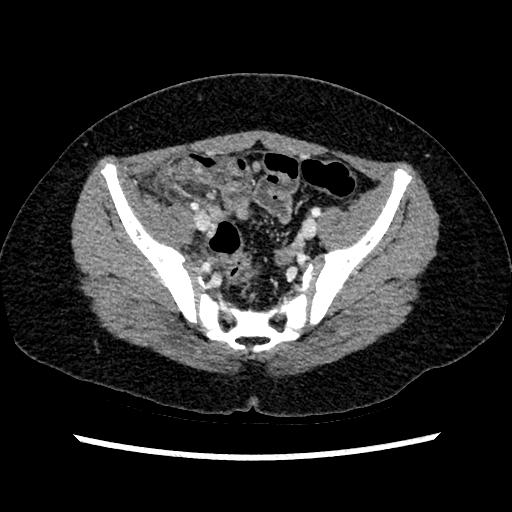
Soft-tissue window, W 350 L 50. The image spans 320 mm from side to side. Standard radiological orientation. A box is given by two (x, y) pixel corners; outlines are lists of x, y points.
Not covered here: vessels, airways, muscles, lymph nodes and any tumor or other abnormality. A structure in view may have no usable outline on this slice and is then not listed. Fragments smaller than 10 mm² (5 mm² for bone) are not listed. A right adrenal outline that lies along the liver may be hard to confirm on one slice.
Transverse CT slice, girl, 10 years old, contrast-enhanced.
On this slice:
Small intestine: outline (267, 150) (275, 150) (298, 160) (298, 188) (292, 195) (293, 212) (285, 225) (257, 203) (249, 206) (244, 221) (236, 219) (222, 202) (219, 189) (193, 178) (196, 167) (184, 155) (193, 152) (218, 157) (242, 156) (258, 181) (264, 172) (261, 158); 20.0 cm²
Large intestine: (177, 159)-(195, 174); outline (223, 219) (231, 220) (236, 224) (243, 237) (244, 251) (247, 253) (250, 252) (252, 255) (251, 270) (247, 278) (238, 284) (233, 284) (226, 278) (222, 260) (210, 251) (207, 244) (210, 236) (217, 229) (218, 222); outline (304, 158) (341, 160) (346, 163) (357, 176) (357, 188) (351, 195) (344, 198) (338, 198) (316, 189) (303, 181) (300, 177) (300, 162); 15.0 cm²
Gonad (ovary): outline (280, 249) (287, 249) (291, 252) (293, 259) (289, 264) (283, 266) (279, 265) (275, 261) (275, 253); 1.0 cm²
Bones: outline (107, 164) (115, 167) (118, 183) (127, 204) (145, 232) (153, 240) (174, 249) (184, 258) (182, 265) (189, 276) (194, 294) (196, 311) (194, 322) (184, 315) (158, 275) (157, 270) (125, 230) (106, 179) (101, 172); outline (202, 294) (205, 294) (218, 306) (217, 323) (224, 333) (227, 333) (238, 324) (236, 317) (230, 311) (231, 309) (240, 312) (250, 311) (264, 314) (276, 310) (267, 319) (267, 324) (277, 332) (282, 333) (287, 327) (288, 321) (286, 313) (281, 311) (282, 306) (302, 294) (306, 297) (305, 320) (301, 327) (293, 330) (298, 334) (294, 339) (283, 340) (268, 349) (255, 350) (255, 346) (266, 344) (270, 341) (270, 338) (265, 335) (240, 335) (234, 340) (244, 347) (235, 349) (227, 342) (212, 339) (207, 335) (209, 330) (199, 316) (200, 296); (301, 264)-(312, 290); outline (398, 169) (402, 169) (411, 178) (399, 200) (388, 228) (373, 248) (349, 273) (320, 320) (314, 324) (311, 323) (310, 313) (316, 292) (315, 283) (324, 266) (324, 256) (331, 251) (353, 246) (367, 233) (390, 196) (394, 173)
Skin surface: outline (236, 72) (294, 74) (349, 88) (406, 117) (452, 156) (487, 201) (510, 246) (510, 297) (499, 325) (489, 337) (460, 359) (420, 375) (386, 401) (336, 415) (299, 418) (272, 417) (251, 411) (208, 415) (165, 407) (70, 377) (36, 361) (20, 348) (1, 297) (0, 248) (1, 240) (35, 186) (83, 132) (118, 108) (180, 82)